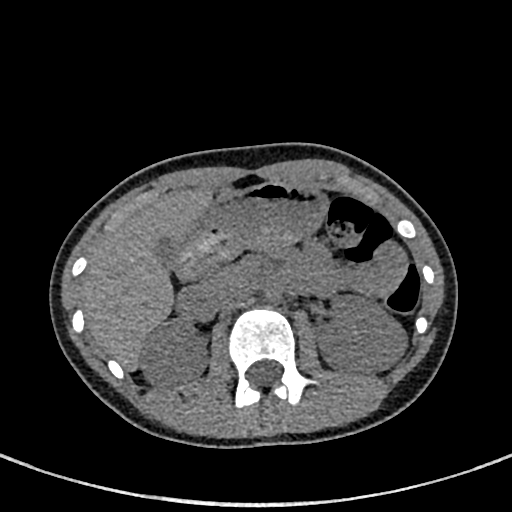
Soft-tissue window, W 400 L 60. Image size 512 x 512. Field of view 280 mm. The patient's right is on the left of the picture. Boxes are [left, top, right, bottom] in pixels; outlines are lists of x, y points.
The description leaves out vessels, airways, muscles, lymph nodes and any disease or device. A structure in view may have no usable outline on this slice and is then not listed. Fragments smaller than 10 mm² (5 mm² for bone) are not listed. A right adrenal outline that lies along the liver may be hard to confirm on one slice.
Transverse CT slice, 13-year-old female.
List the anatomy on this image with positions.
| Structure | Location |
|---|---|
| Spinal canal | [247, 358, 283, 385] |
| Liver | outline 195,188 237,191 211,201 157,238 154,248 173,288 174,306 143,336 136,354 136,368 131,370 108,353 90,329 83,299 87,267 104,240 130,216 154,202 |
| Gallbladder | [156, 234, 174, 264] |
| Stomach | outline 273,181 298,184 329,198 328,208 319,225 300,240 276,249 246,250 209,272 202,270 191,250 176,246 173,231 210,204 |
| Duodenum | [170, 250, 218, 321] |
| Small intestine | outline 309,239 321,241 336,257 353,265 369,263 382,246 394,243 404,250 407,262 401,277 382,296 355,291 323,297 306,296 273,285 228,291 218,279 219,268 247,253 285,250 |
| Large intestine | outline 340,194 353,196 374,207 388,219 394,229 394,235 381,244 368,261 353,262 348,260 327,237 326,218 332,199; outline 410,262 413,262 415,264 419,273 421,285 420,300 414,312 408,315 401,315 392,311 384,303 384,300 402,280 |
| Right kidney | outline 180,317 189,321 207,338 205,368 200,376 191,381 172,386 152,386 139,368 139,355 143,342 153,329 |
| Left kidney | outline 349,294 372,298 386,308 405,330 407,346 400,360 390,369 383,372 340,372 331,368 322,357 316,341 317,328 332,317 330,299 |
| Skeleton | [72, 258, 86, 275]; [72, 310, 84, 331]; [109, 360, 123, 377]; outline 252,310 276,312 284,317 290,327 295,368 302,377 310,380 303,386 299,399 294,404 290,403 286,396 281,398 275,392 285,384 281,380 284,373 283,365 276,359 263,357 250,364 244,372 248,386 259,393 258,400 241,407 236,405 239,372 230,355 230,336 239,317; [398, 220, 415, 237]; [416, 318, 426, 332]; [423, 266, 433, 283] |
| Outer skin contour | outline 278,142 321,144 352,154 393,179 431,218 450,252 457,281 455,326 445,357 428,386 404,410 374,427 344,437 295,445 215,449 177,443 147,433 115,413 87,387 58,343 49,307 50,277 58,251 74,224 96,201 146,166 191,152 |